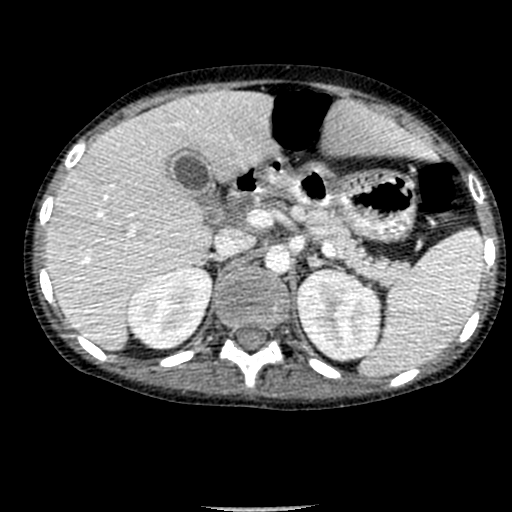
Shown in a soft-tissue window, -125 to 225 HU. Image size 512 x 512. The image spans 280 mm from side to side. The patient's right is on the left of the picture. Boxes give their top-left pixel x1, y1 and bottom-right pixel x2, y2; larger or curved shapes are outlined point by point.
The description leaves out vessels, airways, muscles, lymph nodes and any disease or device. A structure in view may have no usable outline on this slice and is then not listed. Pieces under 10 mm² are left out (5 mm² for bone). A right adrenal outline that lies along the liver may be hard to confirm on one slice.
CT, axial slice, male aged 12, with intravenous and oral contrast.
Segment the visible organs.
Liver: outline [222, 90, 252, 91, 271, 97, 270, 131, 281, 151, 271, 160, 246, 167, 228, 181, 217, 177, 210, 161, 197, 151, 186, 149, 171, 156, 168, 172, 172, 182, 199, 203, 207, 233, 203, 257, 199, 263, 168, 267, 142, 280, 129, 295, 125, 347, 117, 352, 106, 350, 72, 327, 52, 286, 46, 240, 60, 192, 85, 154, 114, 127, 168, 102]; outline [340, 99, 354, 101, 397, 123, 430, 147, 440, 161, 393, 155, 345, 160, 324, 157, 319, 151, 324, 122, 332, 105]; 106.6 cm²
Right kidney: outline [188, 267, 200, 268, 211, 278, 209, 298, 199, 322, 184, 341, 173, 347, 159, 348, 143, 343, 133, 334, 129, 324, 130, 301, 134, 291, 155, 275]; 15.3 cm²
Gallbladder: outline [186, 151, 199, 154, 209, 166, 211, 175, 210, 185, 221, 211, 221, 217, 218, 221, 209, 221, 206, 218, 202, 208, 201, 197, 197, 191, 190, 191, 180, 186, 172, 176, 172, 161, 178, 154]; 5.5 cm²
Stomach: outline [309, 162, 321, 163, 339, 178, 364, 168, 389, 168, 409, 174, 418, 200, 411, 233, 394, 242, 367, 240, 324, 209, 262, 191, 242, 190, 236, 184, 238, 177, 254, 168, 283, 174]; 24.7 cm²
Spinal canal: x1=237 y1=330 x2=265 y2=350
Large intestine: outline [295, 87, 317, 88, 331, 96, 317, 136, 310, 145, 300, 150, 291, 150, 283, 146, 272, 127, 276, 96, 284, 90]; x1=418 y1=162 x2=464 y2=215; 14.8 cm²
Left kidney: outline [324, 268, 336, 269, 364, 281, 377, 296, 380, 315, 378, 336, 372, 348, 357, 359, 341, 360, 327, 355, 308, 338, 300, 322, 297, 307, 300, 285, 309, 275]; 18.1 cm²
Pancreas: outline [312, 209, 321, 210, 337, 217, 372, 256, 406, 262, 409, 266, 389, 287, 384, 287, 360, 274, 348, 265, 326, 232, 321, 229, 310, 228, 305, 224, 299, 212]; 7.9 cm²
Spleen: outline [465, 228, 473, 228, 479, 234, 483, 255, 475, 303, 463, 326, 444, 347, 414, 367, 387, 375, 362, 374, 358, 366, 376, 347, 383, 332, 386, 298, 390, 289, 431, 248]; 30.1 cm²
Bones: x1=40 y1=197 x2=52 y2=223; x1=40 y1=270 x2=52 y2=301; x1=65 y1=144 x2=84 y2=168; x1=78 y1=336 x2=105 y2=360; x1=161 y1=351 x2=192 y2=366; outline [228, 340, 230, 340, 236, 348, 249, 356, 265, 349, 272, 342, 275, 342, 279, 348, 281, 358, 274, 362, 264, 363, 256, 372, 253, 384, 249, 386, 246, 383, 245, 374, 241, 368, 234, 361, 226, 357, 222, 357, 220, 355, 222, 348]; x1=310 y1=359 x2=339 y2=378; x1=391 y1=369 x2=418 y2=386; x1=460 y1=312 x2=478 y2=341; x1=469 y1=174 x2=484 y2=203; x1=483 y1=238 x2=494 y2=266
Skin surface: outline [235, 64, 327, 66, 380, 80, 430, 109, 478, 165, 499, 209, 508, 254, 508, 275, 499, 310, 487, 336, 470, 360, 454, 375, 403, 395, 333, 409, 284, 411, 191, 405, 149, 397, 84, 373, 53, 347, 28, 298, 23, 261, 28, 216, 53, 161, 81, 128, 130, 90, 177, 72]